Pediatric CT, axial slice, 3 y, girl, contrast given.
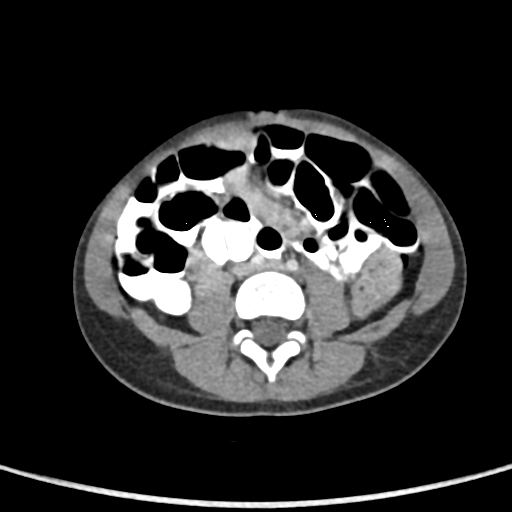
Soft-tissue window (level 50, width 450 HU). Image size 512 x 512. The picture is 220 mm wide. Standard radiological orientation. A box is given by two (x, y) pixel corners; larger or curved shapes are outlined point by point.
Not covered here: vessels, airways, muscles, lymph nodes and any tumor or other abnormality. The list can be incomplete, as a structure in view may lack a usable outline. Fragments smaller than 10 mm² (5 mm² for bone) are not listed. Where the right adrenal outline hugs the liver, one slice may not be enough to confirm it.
Structures:
[{"structure": "small intestine", "location": ["outline (265, 122) (283, 122) (349, 140) (375, 156) (396, 180) (411, 205) (420, 237) (416, 257) (412, 259) (408, 252) (382, 244) (368, 256) (345, 288) (307, 256) (287, 249) (279, 258) (267, 258) (257, 253) (242, 261) (232, 261) (191, 284) (186, 279) (189, 248) (157, 227) (146, 214) (138, 215) (132, 222) (136, 228) (132, 235) (133, 249) (114, 249) (116, 226) (128, 198) (141, 179) (164, 157) (182, 146) (224, 137)"]},
{"structure": "large intestine", "location": ["outline (141, 215) (148, 216) (158, 229) (172, 236) (189, 251) (184, 277) (191, 289) (192, 304) (182, 315) (162, 311) (151, 299) (139, 301) (120, 284) (116, 252) (120, 249) (134, 249) (133, 236) (137, 231) (134, 220)", "outline (380, 246) (387, 246) (410, 255) (407, 276) (400, 291) (387, 304) (367, 319) (356, 321) (350, 311) (349, 289) (364, 263)"]},
{"structure": "skeleton", "location": ["outline (242, 331) (246, 331) (249, 334) (251, 339) (265, 353) (269, 361) (272, 359) (275, 350) (283, 344) (292, 333) (297, 332) (301, 334) (303, 339) (297, 352) (289, 357) (274, 377) (271, 378) (241, 350) (236, 342) (235, 338) (237, 334)", "outline (264, 273) (283, 275) (293, 281) (299, 288) (303, 298) (303, 310) (298, 317) (290, 319) (278, 315) (260, 315) (244, 318) (239, 315) (236, 309) (236, 298) (240, 288) (248, 279)"]},
{"structure": "outer skin contour", "location": ["outline (230, 110) (317, 110) (342, 118) (400, 154) (431, 185) (445, 205) (465, 256) (467, 277) (463, 303) (445, 342) (402, 383) (360, 401) (303, 415) (224, 417) (170, 407) (139, 395) (112, 375) (88, 346) (76, 316) (72, 274) (78, 243) (92, 212) (102, 197) (137, 162) (167, 138) (201, 118)"]}]